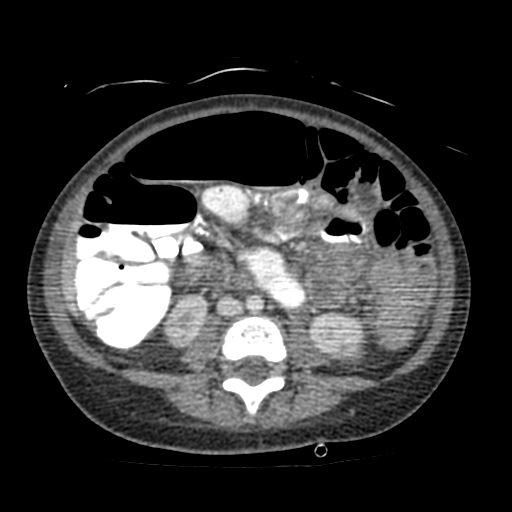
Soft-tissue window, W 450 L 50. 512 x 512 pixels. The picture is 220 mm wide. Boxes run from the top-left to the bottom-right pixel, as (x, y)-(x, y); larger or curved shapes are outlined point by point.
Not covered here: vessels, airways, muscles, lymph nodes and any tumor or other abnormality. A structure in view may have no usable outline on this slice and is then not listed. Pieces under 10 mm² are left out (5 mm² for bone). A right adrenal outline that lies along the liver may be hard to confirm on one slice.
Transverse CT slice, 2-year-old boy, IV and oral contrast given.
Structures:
The liver is at outline (74, 220) (77, 223) (74, 246) (74, 296) (77, 309) (76, 317) (74, 317) (70, 313) (64, 300) (61, 287) (62, 257) (68, 234) (72, 222). The small intestine is at outline (199, 212) (203, 213) (205, 216) (210, 230) (209, 239) (205, 245) (199, 250) (186, 255) (173, 257) (158, 256) (151, 241) (155, 238) (169, 236) (184, 231) (194, 222); outline (309, 123) (345, 131) (395, 164) (409, 182) (429, 222) (438, 260) (437, 282) (424, 324) (407, 349) (385, 352) (379, 347) (374, 334) (374, 298) (361, 280) (353, 285) (345, 306) (340, 309) (318, 309) (312, 304) (306, 280) (310, 252) (308, 237) (297, 236) (269, 245) (255, 240) (250, 233) (253, 203) (245, 189) (285, 192) (302, 183) (309, 165). Large intestine: outline (252, 109) (271, 110) (304, 121) (306, 166) (300, 180) (281, 189) (241, 185) (249, 198) (250, 212) (240, 225) (224, 223) (198, 200) (195, 216) (187, 227) (150, 237) (155, 256) (165, 260) (169, 270) (171, 291) (167, 308) (137, 345) (129, 348) (106, 345) (84, 319) (76, 294) (77, 237) (82, 203) (89, 188) (112, 160) (156, 130) (209, 114) with a hole (175, 181) (208, 183) (198, 199) (188, 187) (175, 184); outline (254, 244) (272, 248) (284, 257) (286, 270) (299, 282) (304, 292) (306, 302) (302, 307) (292, 312) (282, 308) (262, 293) (254, 285) (250, 272) (236, 262) (234, 254) (238, 250). The right kidney is at outline (188, 293) (200, 294) (205, 298) (207, 306) (206, 315) (194, 338) (187, 345) (181, 348) (174, 348) (169, 343) (164, 333) (163, 322) (179, 297). Left kidney: outline (327, 312) (343, 312) (352, 316) (360, 323) (365, 335) (365, 341) (359, 355) (346, 359) (327, 355) (310, 337) (308, 328) (312, 320) (317, 315). Bones at outline (254, 316) (268, 319) (279, 330) (286, 354) (281, 360) (270, 361) (262, 355) (246, 355) (233, 360) (228, 359) (223, 353) (222, 347) (228, 330) (234, 323) (241, 319); outline (277, 376) (283, 379) (284, 383) (282, 387) (277, 390) (268, 392) (260, 401) (254, 413) (250, 413) (248, 411) (245, 402) (239, 394) (234, 391) (225, 389) (222, 385) (224, 381) (229, 378) (238, 378) (250, 386) (256, 386) (271, 377). The skin surface is at outline (222, 96) (302, 101) (333, 110) (367, 126) (428, 178) (457, 224) (470, 274) (469, 312) (461, 343) (445, 376) (431, 395) (407, 418) (381, 433) (319, 447) (242, 456) (203, 456) (141, 445) (111, 433) (86, 416) (66, 393) (38, 344) (27, 303) (28, 267) (40, 227) (60, 192) (100, 150) (140, 121) (174, 106).